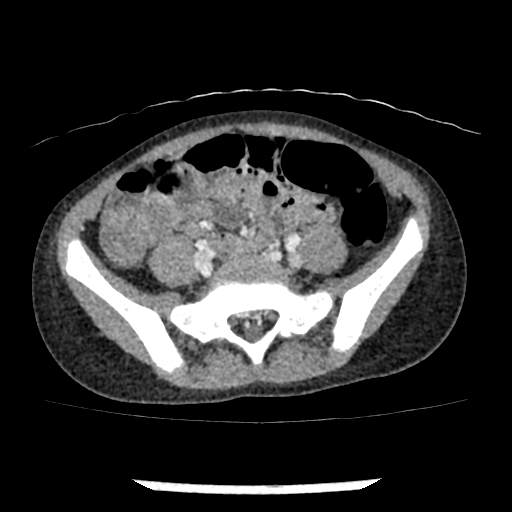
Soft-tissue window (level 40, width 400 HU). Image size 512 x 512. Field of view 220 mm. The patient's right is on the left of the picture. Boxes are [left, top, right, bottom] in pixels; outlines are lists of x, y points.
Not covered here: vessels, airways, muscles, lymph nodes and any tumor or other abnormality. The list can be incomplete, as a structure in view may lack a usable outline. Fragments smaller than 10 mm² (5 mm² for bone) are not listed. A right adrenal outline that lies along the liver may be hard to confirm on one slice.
Transverse CT slice, female, 5 years old, with intravenous contrast.
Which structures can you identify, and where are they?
| Organ or tissue | Where |
|---|---|
| Large bowel | outline 143,164 151,164 158,175 176,172 182,180 175,191 155,199 149,205 148,244 142,262 134,267 120,268 104,255 98,242 98,227 104,203 115,182 126,169; outline 291,138 338,142 353,148 368,161 383,187 388,204 387,231 381,243 368,247 352,246 339,226 340,205 337,200 302,189 285,177 280,159 |
| Small bowel | outline 228,131 285,136 279,156 282,176 300,190 334,199 339,208 337,222 317,222 300,227 276,238 260,252 250,251 227,261 218,257 206,238 195,240 181,233 171,233 150,248 152,204 176,193 184,182 177,170 158,173 154,159 with a hole 250,211 256,214 259,222 258,233 251,241 231,234 214,238 197,225 200,218 206,217 232,229 |
| Bone | outline 73,240 79,241 92,264 116,291 134,303 154,311 159,316 182,360 178,367 170,372 157,365 127,320 103,298 66,271 68,245; outline 226,283 281,284 300,297 325,292 331,299 331,306 321,319 302,334 291,332 284,336 278,332 263,352 260,362 254,363 237,343 225,337 203,342 183,331 170,319 175,307 199,302 219,285 with a hole 262,308 275,309 280,316 274,327 253,344 235,335 226,322 230,314; outline 411,219 417,225 422,240 421,248 404,264 379,295 369,311 356,341 345,350 335,348 333,346 334,328 344,294 368,278 384,263 395,249 |
| Body surface (skin) | outline 250,109 286,110 318,118 408,158 433,178 455,216 465,254 465,291 451,330 435,350 408,368 303,395 243,398 206,404 144,405 115,401 90,391 67,374 54,359 36,322 32,269 46,220 76,186 155,134 194,118 |